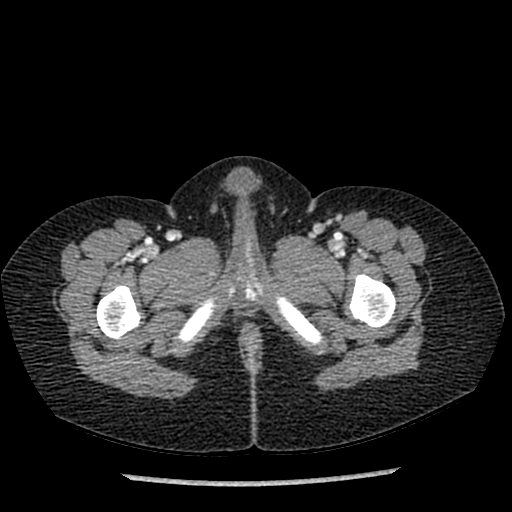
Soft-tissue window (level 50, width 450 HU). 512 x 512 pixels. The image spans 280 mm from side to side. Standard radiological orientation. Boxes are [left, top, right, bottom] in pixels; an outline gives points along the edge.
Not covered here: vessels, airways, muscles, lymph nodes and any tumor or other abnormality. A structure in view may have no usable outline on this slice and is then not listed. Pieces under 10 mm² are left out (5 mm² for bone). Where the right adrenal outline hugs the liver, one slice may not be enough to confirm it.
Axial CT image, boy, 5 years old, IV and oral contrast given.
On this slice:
- Right proximal femur: [97, 286, 140, 337]
- Left proximal femur: [350, 275, 394, 326]
- Other bones: outline 207,300 210,300 213,304 213,307 210,309 212,311 210,315 193,337 188,340 181,339 179,337 181,330 196,311; outline 279,298 285,298 319,332 319,341 315,343 308,341 297,332 280,312 280,308 277,303
- Skin surface: outline 234,156 252,156 272,162 315,191 342,186 394,188 429,202 450,217 480,251 502,302 502,319 495,344 472,389 433,413 389,433 338,448 294,454 274,454 255,449 203,455 166,453 96,435 58,416 34,383 16,344 1,298 1,267 36,227 68,206 110,195 163,199 206,166